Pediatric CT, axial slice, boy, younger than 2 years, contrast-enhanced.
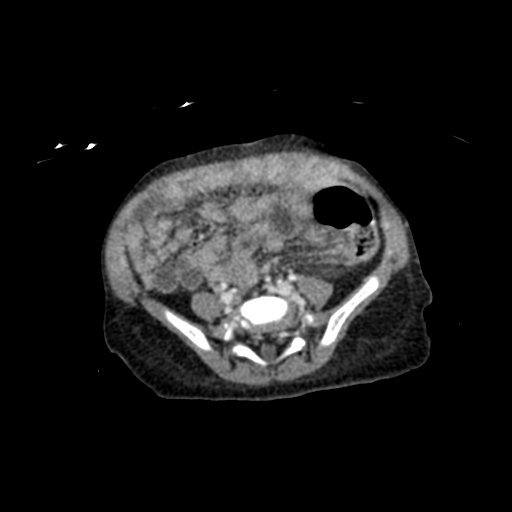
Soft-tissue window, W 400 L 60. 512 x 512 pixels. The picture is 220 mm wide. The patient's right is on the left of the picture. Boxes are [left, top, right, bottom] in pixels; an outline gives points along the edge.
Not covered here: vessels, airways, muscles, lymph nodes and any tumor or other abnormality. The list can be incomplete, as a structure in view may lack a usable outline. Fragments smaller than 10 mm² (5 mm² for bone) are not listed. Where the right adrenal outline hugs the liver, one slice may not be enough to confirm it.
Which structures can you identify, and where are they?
| Structure | Location |
|---|---|
| Small intestine | outline 270,161 315,166 341,180 327,181 308,190 310,213 301,237 287,240 279,251 263,244 254,250 257,280 252,286 203,279 193,289 184,289 179,284 171,292 157,291 155,274 144,256 144,224 134,215 142,202 154,192 187,179 with a hole 234,183 274,183 279,189 260,196 206,200 200,207 200,216 225,223 228,230 223,234 213,234 198,248 193,245 192,224 185,224 176,231 172,229 174,222 168,214 171,206 202,191 |
| Large intestine | outline 131,219 138,221 142,226 142,257 146,266 153,274 155,283 155,287 151,290 147,290 144,288 140,275 134,266 128,251 126,242 126,227 128,221; outline 328,183 351,186 360,191 371,204 379,233 379,245 370,259 352,265 335,265 302,239 311,217 310,191 |
| Skeleton | outline 166,312 171,313 179,319 198,329 203,334 209,346 209,349 204,349 193,342 167,318; [225, 329, 230, 338]; [233, 345, 264, 364]; [240, 296, 287, 324]; [285, 337, 304, 355]; [307, 315, 312, 321]; outline 372,277 375,277 377,279 377,287 360,301 348,314 339,328 334,340 329,344 323,344 321,342 328,327 330,318 336,311 348,302 |
| Outer skin contour | outline 283,133 312,136 362,166 405,216 429,287 428,353 418,366 394,377 284,399 218,401 159,395 132,374 105,338 100,256 110,219 133,185 166,160 213,146 |